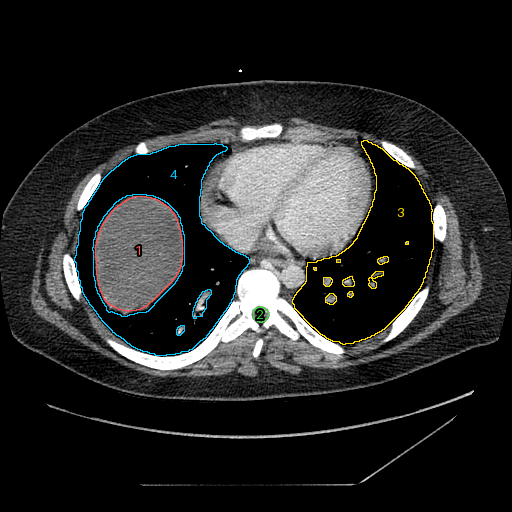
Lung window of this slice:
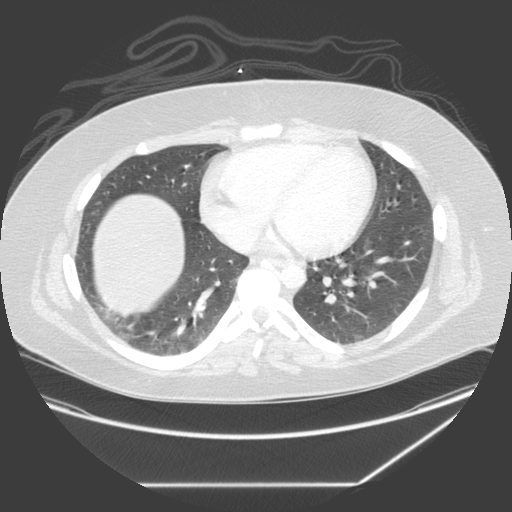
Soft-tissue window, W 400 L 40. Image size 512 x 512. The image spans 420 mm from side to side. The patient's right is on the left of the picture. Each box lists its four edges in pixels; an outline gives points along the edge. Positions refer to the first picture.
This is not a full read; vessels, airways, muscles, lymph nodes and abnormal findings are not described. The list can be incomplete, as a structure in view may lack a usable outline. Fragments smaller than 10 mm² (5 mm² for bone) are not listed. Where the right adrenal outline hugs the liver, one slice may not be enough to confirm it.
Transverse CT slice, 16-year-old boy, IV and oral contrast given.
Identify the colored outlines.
1: liver
2: vertebral canal
3: left lung
4: right lung
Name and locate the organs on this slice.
Right lung: outline (214, 143) (227, 149) (212, 159) (201, 180) (201, 222) (225, 245) (248, 257) (249, 263) (236, 280) (228, 307) (206, 337) (192, 349) (166, 355) (142, 351) (112, 332) (82, 292) (74, 261) (82, 212) (102, 179) (128, 157) (178, 144) with a hole (133, 194) (157, 197) (177, 213) (184, 235) (184, 264) (175, 282) (147, 311) (122, 316) (109, 312) (97, 292) (92, 248) (95, 232) (103, 217) (117, 201) with a hole (208, 289) (211, 293) (206, 299) (206, 307) (201, 316) (194, 318) (195, 303) with a hole (181, 325) (184, 330) (178, 335) (176, 330)
Liver: outline (134, 196) (155, 198) (171, 209) (180, 229) (182, 259) (176, 276) (152, 301) (140, 309) (127, 311) (110, 305) (102, 296) (96, 274) (95, 245) (100, 228) (111, 211)
Heart: outline (268, 141) (341, 144) (356, 152) (366, 163) (372, 180) (372, 198) (355, 235) (336, 253) (324, 257) (246, 256) (225, 244) (203, 224) (199, 199) (210, 162) (238, 146)
Vertebral canal: left=253, top=306, right=268, bottom=322
Esophagus: left=273, top=259, right=283, bottom=266
Left lung: outline (363, 140) (382, 148) (419, 181) (432, 209) (433, 249) (423, 282) (405, 308) (381, 331) (365, 339) (342, 344) (326, 338) (312, 327) (294, 308) (292, 299) (306, 280) (307, 262) (335, 256) (347, 248) (357, 237) (368, 214) (376, 189) (376, 176) (361, 145) with a hole (384, 256) (388, 260) (380, 264) (377, 260) with a hole (376, 271) (383, 274) (373, 278) (371, 276) with a hole (350, 276) (354, 284) (345, 286) (342, 281) with a hole (324, 277) (332, 280) (328, 286) (323, 283) with a hole (370, 277) (376, 283) (374, 288) (368, 284) with a hole (330, 293) (336, 297) (332, 304) (325, 301)
Bone: left=64, top=256, right=79, bottom=297; outline (96, 175) (99, 176) (99, 182) (97, 186) (84, 205) (81, 208) (79, 208) (78, 201) (82, 192) (90, 180); outline (252, 270) (270, 271) (279, 284) (277, 297) (287, 302) (312, 330) (338, 346) (341, 352) (336, 354) (325, 351) (313, 345) (299, 332) (293, 339) (275, 324) (266, 326) (264, 323) (270, 312) (262, 305) (251, 310) (251, 317) (257, 324) (256, 329) (248, 327) (233, 339) (220, 340) (198, 360) (174, 369) (158, 369) (138, 363) (111, 345) (115, 342) (137, 352) (159, 357) (179, 356) (194, 350) (210, 335) (230, 306) (240, 300) (240, 278) with a hole (279, 310) (291, 318) (297, 332) (278, 315); left=137, top=143, right=146, bottom=153; left=242, top=125, right=281, bottom=139; left=254, top=340, right=262, bottom=355; outline (384, 143) (390, 144) (400, 149) (408, 156) (413, 164) (409, 166) (399, 161) (386, 150) (384, 147); outline (424, 290) (427, 292) (427, 294) (416, 314) (399, 333) (389, 339) (388, 337) (392, 331) (396, 319) (408, 307) (418, 294); left=434, top=206, right=445, bottom=239
Body surface (skin): outline (253, 80) (337, 82) (390, 92) (431, 109) (473, 145) (499, 183) (510, 221) (510, 289) (501, 325) (493, 341) (400, 379) (366, 389) (276, 397) (249, 403) (202, 403) (148, 399) (103, 387) (29, 349) (15, 337) (1, 290) (1, 222) (10, 199) (35, 164) (67, 134) (123, 104) (183, 88)